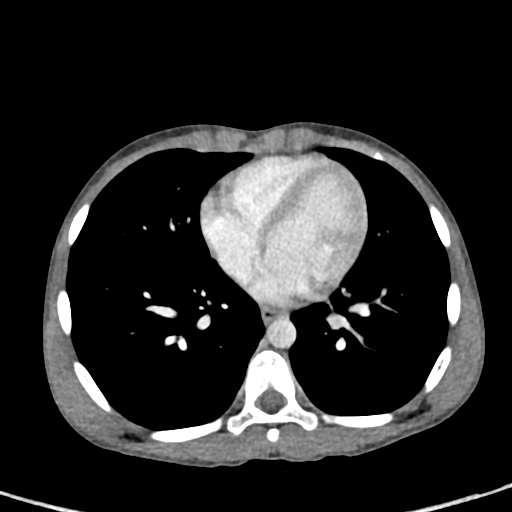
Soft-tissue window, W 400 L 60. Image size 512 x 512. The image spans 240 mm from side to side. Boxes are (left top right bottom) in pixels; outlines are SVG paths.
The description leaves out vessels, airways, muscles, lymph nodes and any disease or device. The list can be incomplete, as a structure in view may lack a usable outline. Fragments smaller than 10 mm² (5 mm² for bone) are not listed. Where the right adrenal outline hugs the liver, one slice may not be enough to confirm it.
CT, axial slice, girl aged 6, with contrast.
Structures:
| Structure | Location |
|---|---|
| Right lung | outline M177 149L200 154L242 152L249 155L246 161L226 171L208 187L199 202L197 217L210 258L257 305L263 334L249 356L239 387L220 415L198 425L153 429L123 415L106 398L80 360L72 340V308L66 280L70 251L98 195L121 172L139 160L156 152Z with a hole M150 303L169 305L179 315L171 320L147 312L144 308Z with a hole M206 312L212 316V323L205 330H198L195 322Z with a hole M172 333L185 337L188 342L186 351H180L174 344L166 348L163 346V338Z |
| Heart | outline M311 152L338 162L357 180L365 201V236L347 271L325 296L292 307L269 305L255 299L222 268L204 237L201 205L215 183L247 162L269 155Z |
| Spinal canal | (257 390 282 412) |
| Esophagus | (261 305 286 324) |
| Left lung | outline M327 148L362 154L398 172L421 197L447 257V331L443 346L413 396L382 413L339 415L321 409L306 394L290 360V349L298 337L291 316L319 304L329 310L323 319L331 331L343 329L365 350L389 355L370 347L364 340L371 336L356 331L332 302L338 293L348 300L353 295L347 286L362 259L370 222L362 184L341 161L326 154Z with a hole M383 285L388 288V293L382 300L398 314L374 304L368 318L345 311L358 299L368 301L376 297Z with a hole M339 335L346 339L347 344L342 352L333 347Z |
| Bones | (57 291 70 333); (68 205 88 243); outline M76 362L87 371L93 380L109 407L108 411L102 408L92 399L78 379L74 368V364Z; outline M217 420H220V425L217 429L192 439L178 442H165L152 437V435L156 432L203 426L211 424Z; outline M265 350L277 353L287 364L297 404L304 411L316 417L317 423L313 429L308 430L295 421L254 422L247 425L238 434L228 429L229 419L237 416L245 405V383L250 364L258 354Z with a hole M269 384L281 392L288 401L282 409L273 415L264 413L253 404Z; (267 429 278 441); (324 414 391 427); outline M446 348H449L450 350L449 362L438 382L430 390L427 391L426 382L428 377L438 357Z; (430 206 450 245); (447 284 460 323) |
| Skin surface | outline M292 122L338 126L382 142L417 168L445 203L461 234L483 316L484 358L472 392L449 417L423 431L368 453L309 462L260 461L227 467H191L125 455L91 443L68 423L52 396L42 343L50 264L58 235L73 204L112 156L145 136L188 125L208 124L251 130Z |